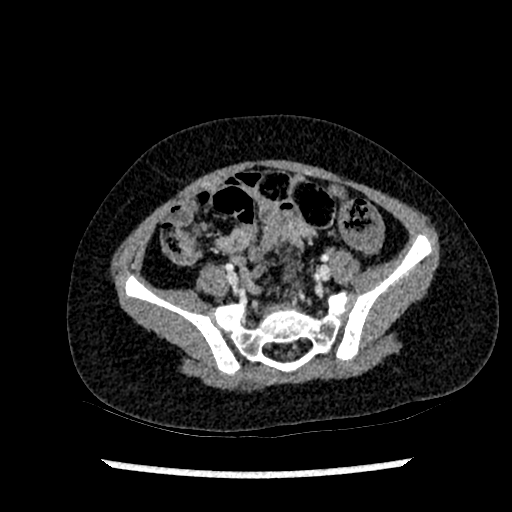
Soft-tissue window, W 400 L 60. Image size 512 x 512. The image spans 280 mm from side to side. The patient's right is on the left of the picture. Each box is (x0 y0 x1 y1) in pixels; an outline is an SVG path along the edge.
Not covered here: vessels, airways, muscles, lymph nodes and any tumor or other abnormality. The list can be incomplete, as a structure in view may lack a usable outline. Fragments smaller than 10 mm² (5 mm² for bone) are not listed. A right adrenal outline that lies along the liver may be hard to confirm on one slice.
Axial CT image, 4 y, male, IV contrast given.
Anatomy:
| Label | Position |
|---|---|
| Small intestine | outline M269 169L298 172L320 186L334 183L348 190L349 195L337 205L332 224L315 232L304 244L303 252L295 243L283 240L274 251H266L258 243H253L237 253H225L215 246L214 241L231 231L235 224L232 217L206 207L198 211L187 225L164 216L172 204L234 172Z |
| Large intestine | (158 220 201 265); (248 246 263 262); (278 242 303 290); (337 197 384 254) |
| Bones | outline M130 276H133L145 288L160 299L190 313L207 316L217 328L232 353L239 365L238 369L232 374L222 371L218 367L211 348L202 333L193 323L182 315L147 300L129 296L126 293L125 283Z; outline M342 292L347 299L344 311L336 316L340 323L329 348L314 354L305 363L289 371L249 359L234 342L232 332L221 327L214 315L217 308L239 304L244 299L240 325L245 330H255L269 315L287 310L321 321L329 313V298Z with a hole M300 337L308 338L312 342V347L298 360L277 362L266 357L261 351L265 343L288 342Z; outline M419 235H423L427 238L430 243L431 251L410 268L406 274L404 273L390 284L375 299L363 323L357 352L346 360L339 358L336 354L344 336L349 314L357 298L378 286L401 264Z |
| Skin surface | outline M262 114L319 118L365 136L427 180L462 218L491 270L499 317L489 357L461 389L443 397L363 417L219 433L142 423L101 402L87 388L70 351L66 308L74 257L96 210L125 171L160 140L210 120Z |